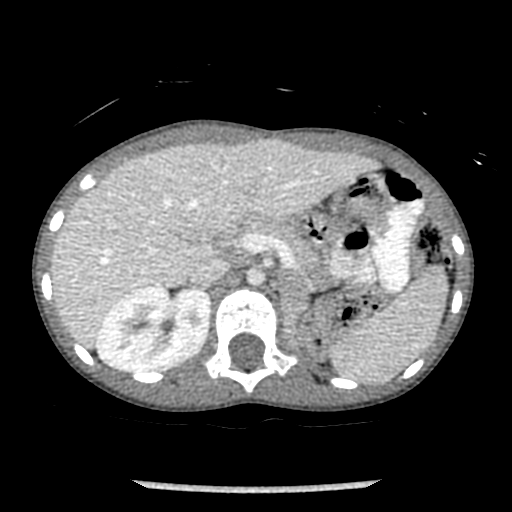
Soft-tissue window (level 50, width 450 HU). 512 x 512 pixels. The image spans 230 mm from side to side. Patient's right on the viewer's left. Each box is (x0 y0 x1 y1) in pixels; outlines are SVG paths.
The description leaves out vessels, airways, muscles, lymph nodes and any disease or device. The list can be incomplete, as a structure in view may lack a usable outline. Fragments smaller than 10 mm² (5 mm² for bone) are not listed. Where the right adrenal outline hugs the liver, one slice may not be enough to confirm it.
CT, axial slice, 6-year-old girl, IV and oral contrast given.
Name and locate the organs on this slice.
Vertebral canal: (230 335 261 365)
Liver: outline M260 141L358 154L376 158L384 165L337 188L310 207L277 212L261 207L259 214L249 221L204 241L195 239L193 243L196 246L228 257L231 268L220 278L203 285L151 284L127 292L103 319L95 348L91 350L80 344L63 321L53 293L54 247L60 228L75 203L104 177L147 154L189 145Z
Spleen: outline M431 271L444 273L447 287L439 324L428 347L383 383H360L342 376L333 363L336 342L395 299L417 278Z
Stomach: (309 222 342 246)
Small bowel: outline M381 170H391L412 182L422 200V209L413 231L407 282L395 294L379 286L337 282L323 256L327 241L321 232L325 230L339 232L350 220L374 230L386 227L389 199L374 177Z
Large bowel: outline M365 284L382 286L388 293L387 299L336 339L325 363H316L302 353L296 343V328L313 306L314 299L323 292L339 291Z; (328 175 390 230); (410 210 453 275)
Right kidney: outline M153 287L164 288L172 297L179 290L203 292L209 298L210 306L206 340L193 356L159 371L120 370L105 364L97 350L98 333L105 317L124 297L139 289Z
Bone: (41 274 52 299); (49 211 64 231); (74 344 93 364); (80 174 95 189); (134 372 162 383); outline M243 289L263 295L271 304L276 318L275 346L284 355L296 359L283 375L275 370L259 380L249 392L230 377L219 374L213 378L206 366L217 351L218 336L215 322L218 308L226 296Z with a hole M243 331L256 334L265 344L263 360L266 367L250 374L228 368L230 357L227 345L234 335Z; (331 377 356 389); (403 360 423 377); (453 236 462 252); (453 294 460 311)
Body surface (skin): outline M193 119L224 120L276 129L326 127L366 134L398 147L437 181L455 206L467 232L473 257V286L465 317L455 338L435 367L418 384L383 403L339 412H308L251 404L205 411L165 412L134 405L107 393L67 362L43 323L32 283L34 247L46 212L68 180L96 156L147 130Z